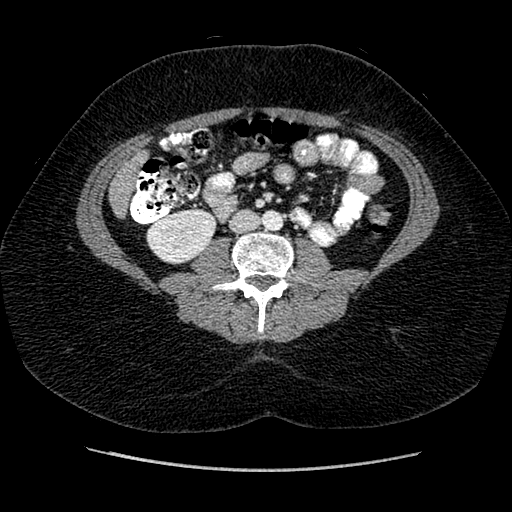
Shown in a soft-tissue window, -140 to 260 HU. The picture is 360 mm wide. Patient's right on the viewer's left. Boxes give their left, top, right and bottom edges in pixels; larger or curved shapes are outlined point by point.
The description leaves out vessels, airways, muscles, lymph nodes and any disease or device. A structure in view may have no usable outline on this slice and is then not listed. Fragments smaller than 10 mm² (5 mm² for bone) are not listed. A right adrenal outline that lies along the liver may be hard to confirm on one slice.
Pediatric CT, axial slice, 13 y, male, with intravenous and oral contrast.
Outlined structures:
The liver is at outline (143, 150) (147, 150) (149, 153) (139, 166) (137, 177) (129, 196) (126, 213) (124, 217) (120, 219) (116, 216) (110, 205) (108, 195) (109, 187) (112, 179) (120, 167) (134, 154). The large intestine is at outline (200, 127) (209, 128) (214, 145) (206, 159) (192, 167) (201, 181) (198, 193) (191, 199) (186, 197) (179, 207) (154, 221) (136, 222) (130, 212) (130, 203) (136, 193) (136, 183) (143, 163) (151, 157) (168, 159) (172, 156) (159, 145) (158, 142) (162, 138); left=217, top=130, right=223, bottom=140; outline (241, 117) (280, 118) (302, 122) (309, 126) (310, 131) (307, 138) (296, 141) (291, 145) (255, 149) (247, 140) (241, 140) (233, 133) (232, 123) (235, 119); outline (376, 203) (390, 204) (393, 208) (393, 212) (387, 222) (383, 234) (380, 237) (374, 238) (370, 233) (370, 223) (366, 218) (366, 211) (370, 205). Right kidney: outline (190, 209) (205, 211) (214, 218) (215, 228) (213, 234) (203, 250) (191, 259) (178, 263) (166, 262) (151, 249) (146, 240) (146, 233) (161, 218). Small intestine at outline (221, 171) (230, 172) (235, 177) (235, 183) (230, 192) (235, 194) (238, 198) (237, 208) (223, 225) (218, 222) (212, 210) (206, 204) (201, 195) (206, 180) (211, 175); outline (245, 152) (267, 152) (270, 155) (270, 159) (263, 166) (239, 175) (233, 170) (232, 165) (234, 160) (239, 155); outline (280, 163) (288, 164) (295, 170) (296, 180) (293, 183) (288, 185) (282, 185) (275, 180) (273, 176) (273, 169) (277, 164); outline (328, 132) (336, 133) (341, 139) (353, 139) (360, 150) (371, 152) (377, 160) (377, 172) (385, 182) (378, 192) (370, 196) (361, 216) (350, 228) (331, 245) (321, 246) (299, 224) (291, 221) (288, 214) (300, 206) (308, 211) (313, 220) (324, 219) (330, 222) (340, 203) (349, 171) (345, 167) (321, 161) (313, 166) (299, 165) (293, 157) (292, 146) (305, 140) (313, 142) (318, 135). The skeleton is at outline (261, 233) (285, 239) (291, 247) (293, 257) (282, 278) (287, 286) (279, 297) (273, 296) (266, 302) (263, 330) (260, 332) (258, 331) (259, 306) (254, 297) (245, 297) (244, 292) (238, 287) (222, 289) (214, 288) (214, 286) (234, 282) (239, 278) (239, 270) (233, 262) (233, 249) (241, 237) (247, 234) with a hole (255, 273) (262, 275) (268, 273) (281, 279) (265, 291) (260, 291) (244, 280) (246, 276). Outer skin contour: outline (243, 43) (272, 46) (323, 44) (370, 61) (422, 102) (501, 201) (510, 219) (509, 298) (493, 349) (479, 379) (464, 397) (444, 409) (401, 425) (363, 431) (311, 429) (275, 417) (264, 417) (218, 433) (152, 435) (112, 425) (68, 405) (50, 393) (27, 368) (1, 294) (0, 241) (1, 234) (41, 167) (93, 100) (119, 77) (174, 52).